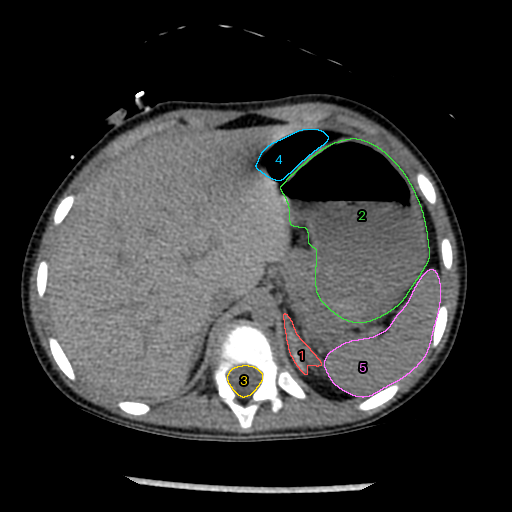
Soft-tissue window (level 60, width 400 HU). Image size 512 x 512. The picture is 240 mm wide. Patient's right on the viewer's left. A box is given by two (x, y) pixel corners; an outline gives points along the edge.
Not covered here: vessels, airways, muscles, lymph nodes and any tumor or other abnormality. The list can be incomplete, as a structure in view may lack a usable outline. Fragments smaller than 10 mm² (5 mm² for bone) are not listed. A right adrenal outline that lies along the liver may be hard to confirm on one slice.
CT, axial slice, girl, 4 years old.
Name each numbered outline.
1: left adrenal gland
2: stomach
3: spinal canal
4: large intestine
5: spleen
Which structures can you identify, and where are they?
- Liver: outline (288, 123) (300, 126) (264, 144) (255, 154) (252, 166) (272, 183) (283, 199) (290, 234) (289, 247) (265, 266) (249, 291) (204, 321) (191, 352) (183, 387) (167, 399) (148, 402) (114, 395) (89, 383) (74, 367) (56, 335) (48, 299) (55, 245) (87, 182) (109, 161) (152, 138) (199, 130) (262, 128); 100.5 cm²
- Right adrenal gland: outline (211, 318) (214, 319) (207, 329) (202, 349) (191, 367) (202, 334) (202, 330) (206, 322)
- Spinal canal: (227, 365)-(262, 397)
- Large intestine: outline (302, 129) (321, 130) (328, 136) (328, 139) (281, 180) (272, 179) (256, 168) (255, 165) (261, 152) (268, 145); 4.7 cm²
- Pancreas: outline (292, 248) (308, 249) (313, 253) (312, 287) (315, 298) (327, 311) (349, 326) (347, 333) (339, 342) (321, 353) (304, 335) (278, 265) (279, 261); 7.3 cm²
- Stomach: outline (350, 138) (377, 146) (403, 171) (421, 206) (429, 247) (428, 261) (403, 300) (387, 313) (366, 322) (343, 319) (320, 300) (315, 286) (316, 250) (308, 243) (307, 230) (290, 224) (288, 204) (280, 189) (286, 179) (317, 152) (334, 142); 41.4 cm²
- Left adrenal gland: outline (284, 313) (287, 314) (292, 321) (295, 331) (299, 337) (321, 362) (321, 365) (318, 366) (308, 365) (307, 374) (304, 374) (299, 369) (290, 355) (284, 328); 2.1 cm²
- Spleen: outline (429, 269) (435, 270) (439, 278) (440, 302) (423, 359) (405, 376) (369, 396) (355, 396) (335, 385) (324, 367) (327, 354) (345, 342) (372, 337) (384, 331); 15.1 cm²
- Bones: (37, 262)-(47, 295); (50, 339)-(74, 379); (54, 196)-(73, 223); (119, 402)-(148, 414); outline (242, 326) (248, 326) (259, 331) (268, 343) (272, 361) (276, 366) (275, 396) (281, 403) (280, 407) (274, 411) (271, 399) (255, 400) (253, 395) (261, 385) (263, 372) (253, 364) (233, 362) (224, 374) (234, 393) (232, 401) (243, 408) (251, 405) (256, 406) (248, 427) (241, 425) (229, 404) (219, 394) (216, 380) (220, 366) (230, 361) (223, 355) (224, 344) (229, 334) (237, 327); (278, 372)-(304, 398); (360, 386)-(397, 410); (418, 174)-(435, 203); (434, 307)-(447, 345); (441, 239)-(452, 268)
- Skin surface: outline (298, 94) (340, 96) (378, 112) (415, 145) (443, 185) (463, 238) (467, 287) (457, 334) (437, 372) (408, 401) (382, 419) (355, 431) (305, 439) (180, 439) (125, 427) (75, 405) (58, 390) (42, 368) (28, 336) (20, 295) (22, 268) (30, 238) (60, 183) (103, 132) (127, 118) (144, 114) (158, 102) (199, 100) (234, 103)